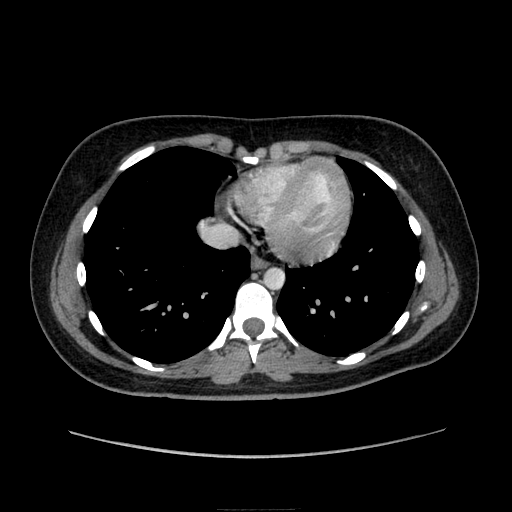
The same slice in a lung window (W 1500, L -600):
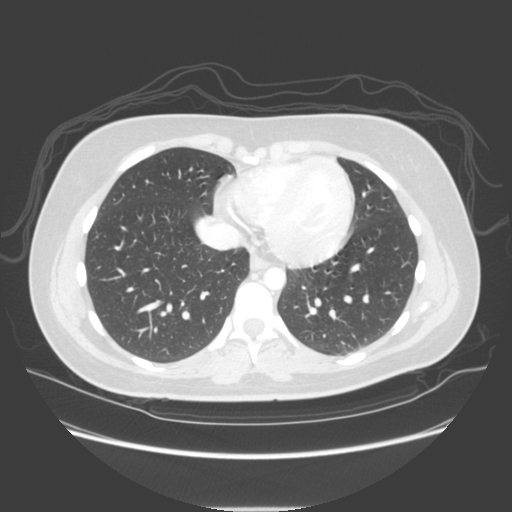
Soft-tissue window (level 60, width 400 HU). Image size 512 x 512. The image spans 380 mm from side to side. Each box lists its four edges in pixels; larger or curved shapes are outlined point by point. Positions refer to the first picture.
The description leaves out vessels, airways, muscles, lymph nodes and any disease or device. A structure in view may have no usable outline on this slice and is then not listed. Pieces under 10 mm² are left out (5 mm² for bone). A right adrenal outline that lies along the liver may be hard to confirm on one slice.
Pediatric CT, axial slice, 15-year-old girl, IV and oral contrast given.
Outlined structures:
- Spinal canal: left=243, top=318, right=263, bottom=336
- Right lung: outline (177, 146) (216, 154) (233, 165) (234, 174) (222, 177) (213, 194) (213, 212) (195, 222) (195, 233) (203, 244) (216, 250) (243, 247) (249, 253) (249, 272) (237, 287) (233, 306) (219, 332) (192, 355) (158, 363) (127, 351) (108, 334) (94, 310) (86, 286) (84, 252) (86, 236) (98, 209) (118, 177) (141, 160) with a hole (203, 291) (208, 294) (202, 300) (199, 295) with a hole (156, 300) (160, 304) (149, 312) (138, 310) with a hole (169, 303) (172, 310) (167, 312) (165, 307) with a hole (184, 311) (190, 315) (186, 320) (181, 316)
- Left lung: outline (338, 158) (364, 166) (391, 190) (417, 242) (418, 258) (413, 288) (391, 327) (355, 351) (327, 355) (299, 341) (288, 330) (276, 304) (286, 283) (288, 269) (307, 268) (327, 260) (348, 237) (354, 213) (354, 191) with a hole (356, 263) (360, 268) (353, 272) (351, 267) with a hole (346, 295) (352, 299) (349, 303) (343, 299) with a hole (308, 304) (316, 308) (314, 314) (309, 312)
- Heart: outline (305, 154) (328, 156) (341, 168) (351, 187) (353, 208) (347, 231) (336, 251) (317, 263) (295, 266) (257, 254) (236, 227) (216, 214) (214, 201) (220, 186) (239, 170) (253, 164)
- Esophagus: left=256, top=268, right=265, bottom=275
- Right breast: outline (149, 116) (166, 117) (170, 124) (169, 133) (160, 139) (143, 141) (125, 153) (77, 208) (71, 219) (64, 221) (55, 217) (47, 208) (47, 199) (73, 150) (101, 128) (124, 120)
- Left breast: outline (365, 117) (399, 124) (419, 136) (432, 149) (457, 192) (459, 209) (454, 215) (439, 219) (432, 217) (390, 172) (354, 144) (352, 129)
- Bones: left=76, top=263, right=85, bottom=285; left=83, top=208, right=96, bottom=231; left=89, top=312, right=102, bottom=333; outline (149, 147) (152, 147) (153, 150) (148, 155) (123, 169) (120, 168) (128, 158) (135, 153); outline (135, 357) (149, 362) (155, 368) (163, 369) (161, 371) (152, 371) (143, 368) (133, 360); outline (228, 318) (230, 322) (230, 329) (225, 337) (223, 344) (220, 347) (211, 349) (209, 347) (210, 345) (218, 337); outline (246, 284) (257, 284) (266, 290) (271, 298) (272, 314) (276, 318) (280, 318) (286, 330) (297, 344) (296, 345) (275, 326) (271, 329) (276, 334) (275, 337) (258, 339) (257, 337) (264, 330) (265, 325) (258, 317) (249, 317) (242, 323) (242, 329) (249, 337) (248, 340) (241, 337) (230, 337) (235, 331) (232, 318) (236, 311) (238, 292); left=243, top=157, right=257, bottom=163; left=248, top=344, right=259, bottom=362; outline (356, 353) (363, 353) (363, 358) (352, 364) (342, 364) (338, 362) (339, 360) (344, 360); outline (366, 162) (387, 174) (393, 180) (396, 186) (394, 188) (391, 187) (371, 169) (366, 164); left=393, top=312, right=408, bottom=333; left=409, top=216, right=420, bottom=234; left=416, top=261, right=425, bottom=281
- Skin surface: outline (172, 114) (232, 118) (352, 114) (390, 120) (420, 136) (434, 150) (451, 177) (477, 252) (477, 301) (460, 339) (443, 356) (426, 365) (346, 391) (291, 399) (213, 401) (130, 395) (96, 385) (74, 371) (50, 344) (32, 302) (30, 257) (42, 209) (65, 160) (91, 133) (122, 120)